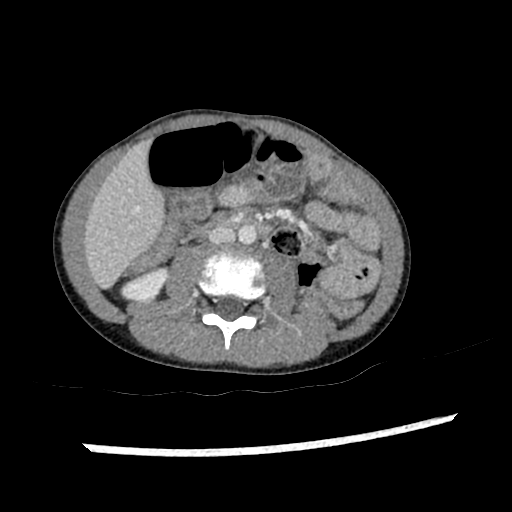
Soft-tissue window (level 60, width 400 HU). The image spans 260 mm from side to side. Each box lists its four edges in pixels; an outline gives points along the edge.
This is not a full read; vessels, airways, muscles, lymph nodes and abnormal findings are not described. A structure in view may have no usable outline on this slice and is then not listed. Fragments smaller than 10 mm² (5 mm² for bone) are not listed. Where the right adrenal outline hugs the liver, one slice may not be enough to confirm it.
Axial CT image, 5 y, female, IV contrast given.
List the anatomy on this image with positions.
Liver at outline (146, 138) (150, 139) (145, 152) (146, 172) (163, 196) (163, 223) (155, 239) (123, 268) (109, 286) (101, 288) (88, 269) (84, 253) (84, 233) (90, 206) (121, 156). Duodenum: outline (220, 217) (237, 222) (248, 218) (252, 218) (266, 224) (271, 229) (267, 236) (262, 237) (252, 224) (244, 224) (237, 228) (217, 225) (214, 221). The small intestine is at outline (221, 120) (257, 124) (329, 158) (336, 165) (317, 190) (317, 195) (333, 205) (368, 208) (372, 212) (381, 234) (381, 245) (376, 253) (381, 270) (375, 288) (357, 315) (340, 319) (316, 296) (297, 295) (294, 261) (272, 250) (268, 238) (275, 228) (283, 225) (298, 228) (311, 240) (314, 236) (308, 221) (285, 203) (267, 205) (251, 213) (241, 210) (217, 216) (205, 234) (185, 240) (187, 226) (168, 208) (164, 193) (148, 174) (147, 149) (160, 132). Large intestine at outline (168, 211) (171, 212) (174, 217) (186, 228) (186, 233) (179, 242) (173, 254) (163, 263) (143, 271) (133, 277) (123, 276) (122, 273) (125, 267) (152, 244) (160, 235) (164, 225) (165, 213); outline (308, 296) (316, 298) (323, 304) (328, 312) (328, 316) (326, 319) (314, 312) (295, 310) (300, 299); outline (335, 168) (341, 169) (357, 185) (366, 199) (366, 206) (356, 207) (335, 204) (326, 201) (318, 194) (318, 191) (326, 184) (332, 171). Right kidney: outline (160, 267) (166, 267) (168, 269) (168, 274) (164, 283) (152, 301) (144, 302) (126, 297) (122, 294) (122, 287) (127, 282) (149, 270). Bones: outline (222, 255) (229, 256) (236, 260) (252, 259) (257, 262) (260, 268) (258, 273) (253, 277) (251, 285) (254, 288) (262, 287) (263, 292) (254, 298) (245, 298) (234, 293) (207, 293) (200, 285) (200, 282) (207, 284) (211, 282) (211, 277) (205, 274) (206, 265) (208, 260) (212, 257) (215, 256) (219, 258); outline (208, 313) (216, 314) (226, 321) (233, 321) (241, 316) (253, 317) (255, 318) (255, 324) (253, 327) (249, 329) (238, 328) (231, 335) (229, 346) (226, 348) (224, 335) (221, 329) (215, 324) (206, 324) (203, 322) (203, 316). Skin surface at outline (189, 110) (239, 116) (276, 116) (299, 123) (335, 145) (386, 189) (407, 230) (409, 276) (397, 311) (369, 344) (340, 361) (298, 373) (248, 375) (201, 371) (163, 365) (124, 351) (96, 332) (75, 310) (58, 278) (53, 251) (54, 225) (67, 192) (84, 169) (106, 149) (156, 120).